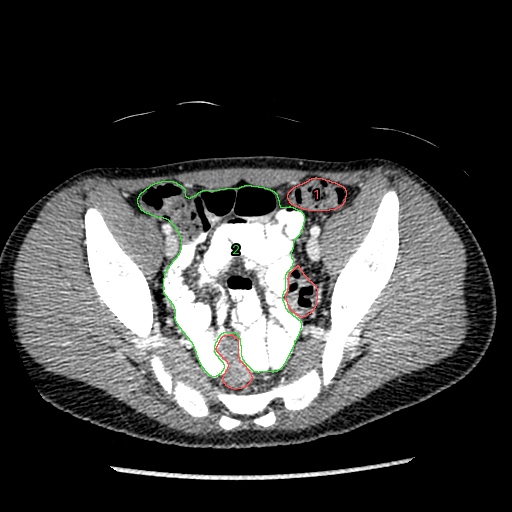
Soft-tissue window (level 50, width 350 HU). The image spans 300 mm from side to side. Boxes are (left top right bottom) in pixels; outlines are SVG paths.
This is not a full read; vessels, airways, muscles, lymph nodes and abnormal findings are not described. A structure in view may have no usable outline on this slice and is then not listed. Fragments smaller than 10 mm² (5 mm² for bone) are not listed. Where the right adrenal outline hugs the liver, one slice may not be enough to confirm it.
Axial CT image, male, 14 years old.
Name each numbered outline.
1: large intestine
2: small intestine
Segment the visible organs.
- Small intestine: outline M161 181L181 185L189 198L202 190L244 185L264 187L277 194L281 207L290 206L303 213V226L293 243V263L285 275L282 295L285 307L300 320L301 328L285 363L277 371H253L242 359L240 339L233 332L222 333L214 346L215 353L224 364L221 373L211 376L201 366L192 343L175 321L173 305L163 292L164 273L180 251V236L167 219L144 212L137 203L141 192Z
- Large intestine: outline M230 334H232L238 339L239 359L246 366L252 376L250 382L246 386L241 388H231L225 385L222 377L227 369L228 364L215 349L220 338L224 335Z; (285 265 317 317); (287 177 346 210)
- Skeleton: outline M91 208L100 213L118 245L146 280L152 302V323L145 335L133 333L117 319L99 299L100 296L93 285L85 242V215Z; outline M156 359L161 363L163 370L170 376L172 383L171 393H169L161 384L153 369L152 363Z; outline M178 382L194 390L200 395L207 408V413L205 415L194 416L178 403L174 393L175 388L178 385Z; outline M312 370H315L319 378V391L307 405L300 409L294 410L287 408L284 399L280 396H276L261 410L254 413H236L218 397L220 394H233L237 396L262 394L271 391L274 388L291 384Z; (219 416 239 429); (254 412 275 426); outline M390 191L395 193L399 208L398 252L392 272L367 312L343 338L339 364L329 382L324 384L322 356L333 331L330 310L334 286L341 273L339 271L357 251L356 248L372 226L382 198Z
- Outer skin contour: outline M231 156H283L325 161L378 158L398 163L430 184L466 222L491 273L496 297L495 328L489 346L476 366L461 380L431 398L353 431L307 443L259 449H189L143 441L77 419L49 403L22 359L1 298V244L34 203L66 179L85 170L143 168Z